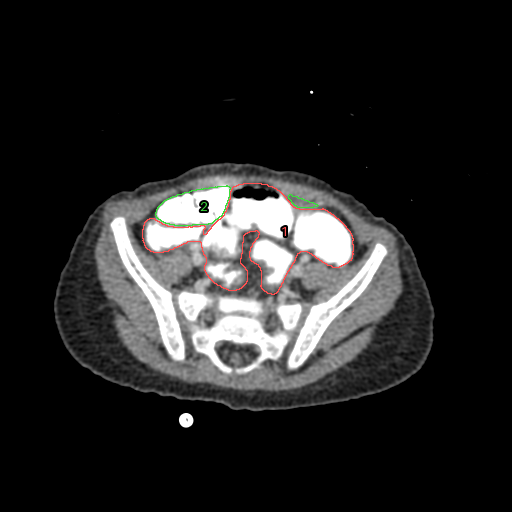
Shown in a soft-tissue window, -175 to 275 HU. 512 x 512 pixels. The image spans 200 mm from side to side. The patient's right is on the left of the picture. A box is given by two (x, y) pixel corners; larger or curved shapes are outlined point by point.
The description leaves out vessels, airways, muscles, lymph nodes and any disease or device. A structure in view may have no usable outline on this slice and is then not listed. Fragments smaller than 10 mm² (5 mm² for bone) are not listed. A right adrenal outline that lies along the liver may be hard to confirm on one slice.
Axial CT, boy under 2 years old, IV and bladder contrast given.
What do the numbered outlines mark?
1: large intestine
2: small intestine
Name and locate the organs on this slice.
Large intestine at outline (243, 183) (267, 184) (279, 190) (296, 208) (323, 208) (333, 214) (352, 235) (351, 260) (332, 267) (301, 251) (278, 291) (271, 294) (261, 288) (260, 268) (249, 257) (250, 247) (259, 233) (256, 230) (243, 236) (240, 262) (247, 270) (247, 281) (236, 290) (223, 288) (208, 277) (204, 270) (206, 258) (199, 241) (188, 241) (163, 252) (153, 252) (145, 247) (142, 229) (147, 219) (154, 218) (174, 227) (204, 225) (205, 234) (224, 214) (232, 187). Small intestine: (155, 185)-(230, 225); (288, 194)-(318, 207). Bones: outline (117, 217) (124, 219) (131, 247) (142, 266) (156, 282) (171, 294) (175, 318) (179, 325) (184, 346) (182, 359) (175, 359) (169, 353) (162, 340) (158, 320) (149, 300) (120, 257) (110, 225); (178, 292)-(211, 321); outline (220, 298) (257, 302) (261, 310) (255, 318) (263, 331) (272, 337) (283, 333) (288, 338) (281, 353) (276, 358) (263, 359) (248, 371) (239, 372) (237, 370) (246, 368) (258, 360) (262, 353) (260, 347) (252, 342) (240, 343) (226, 339) (218, 340) (214, 344) (213, 350) (218, 359) (231, 370) (228, 373) (219, 368) (207, 354) (198, 351) (192, 339) (195, 327) (199, 330) (209, 330) (227, 315) (219, 308); (277, 304)-(301, 330); outline (378, 243) (386, 249) (386, 253) (365, 289) (330, 322) (307, 357) (298, 366) (290, 367) (288, 364) (290, 354) (310, 309) (314, 305) (326, 302) (350, 281) (362, 268). The skin surface is at outline (216, 163) (239, 163) (310, 174) (356, 198) (406, 240) (426, 284) (433, 314) (433, 338) (429, 352) (410, 377) (379, 392) (349, 400) (295, 408) (248, 410) (130, 388) (97, 375) (70, 354) (57, 327) (55, 298) (64, 265) (91, 214) (103, 202) (124, 191) (197, 166).